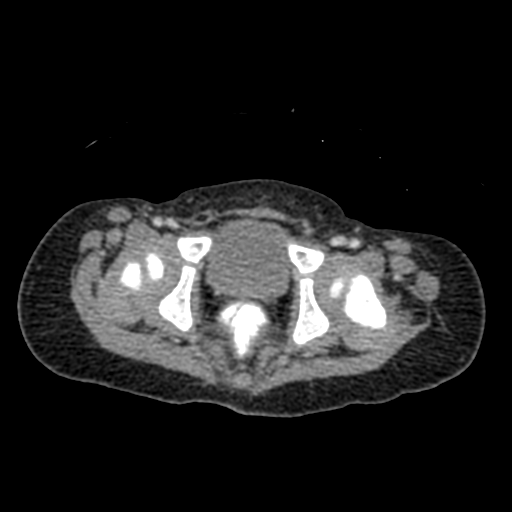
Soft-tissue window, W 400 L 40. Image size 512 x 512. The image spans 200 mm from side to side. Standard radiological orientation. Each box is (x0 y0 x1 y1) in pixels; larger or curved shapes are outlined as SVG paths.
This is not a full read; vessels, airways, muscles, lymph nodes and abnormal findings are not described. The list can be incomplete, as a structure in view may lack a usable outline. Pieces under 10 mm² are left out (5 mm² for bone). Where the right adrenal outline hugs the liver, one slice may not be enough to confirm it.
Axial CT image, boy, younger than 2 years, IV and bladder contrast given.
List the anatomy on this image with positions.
Right femoral head at (119 262 141 289); (146 252 164 280); about 1.4 cm² on this slice. Urinary bladder: outline M239 219L275 223L284 230L287 236L289 287L282 295L272 298L242 297L207 283L206 263L214 237L222 225Z; about 8.7 cm² on this slice. Rectum at outline M234 298H245L262 303L270 319L265 334L255 353L248 361H238L232 357L216 323V314L221 305L227 300Z; about 3.8 cm² on this slice. The left femoral head is at (330 278 343 299); (343 274 386 329); about 2.9 cm² on this slice. Other bones: outline M184 266H189L195 269V273L193 275L194 277L191 283V290L189 292V311L191 314L192 323L185 331L180 329L159 312L160 302L178 284L182 275V268Z; (177 236 211 262); (288 244 323 274); outline M304 278H309L313 281L312 290L314 299L318 307L327 318L329 324L327 329L321 335H317L304 343L299 344L294 340L293 334L300 314V281Z. Outer skin contour: outline M252 179L305 187L331 199L348 214L369 225L433 235L459 248L471 261L485 299V326L470 363L441 384L394 399L298 416H260L214 404L156 400L68 378L48 368L31 351L19 321V290L35 248L60 217L77 206L102 199L159 201L201 186Z.